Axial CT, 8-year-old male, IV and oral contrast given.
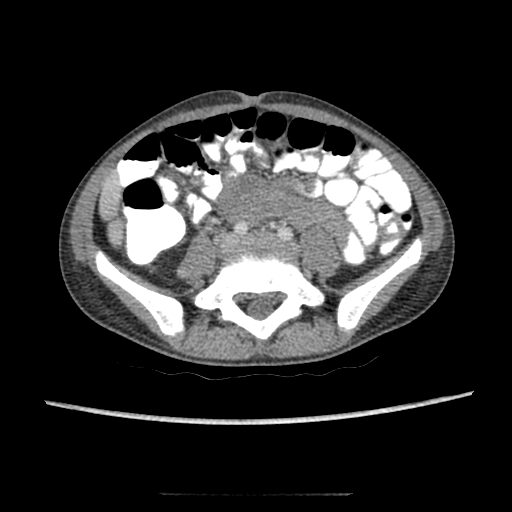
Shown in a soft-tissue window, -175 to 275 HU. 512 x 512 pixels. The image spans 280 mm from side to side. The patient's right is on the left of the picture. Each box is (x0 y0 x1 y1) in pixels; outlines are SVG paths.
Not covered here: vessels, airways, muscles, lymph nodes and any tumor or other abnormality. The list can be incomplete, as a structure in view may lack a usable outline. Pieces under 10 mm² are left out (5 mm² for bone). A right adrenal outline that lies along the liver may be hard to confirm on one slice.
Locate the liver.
Outline M111 171H115L117 173L120 184L118 213L122 219V230L120 238L116 241L110 238L107 229V222L102 219L99 212L100 194L104 183Z.
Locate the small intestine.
Outline M242 131H252L277 156L293 150L350 157L357 142L364 140L395 169L411 193L412 204L406 210L383 214L373 253L363 263L351 266L343 262L334 239L320 225L299 228L272 219H234L217 212L196 223L192 195L210 166L206 146Z.
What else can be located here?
- Large intestine: outline M251 106L346 128L354 134L351 150L336 154L292 147L273 148L250 131L205 143L207 165L185 199V235L179 242L158 252L149 262H134L128 252V214L119 168L125 154L140 138L162 126Z; outline M410 210L412 211V221L406 235L399 245L391 253L384 256L381 255L380 241L384 234L390 216L398 213H405Z
- Bones: outline M99 252H101L119 272L132 281L176 300L182 309V328L173 335L164 333L149 310L142 303L98 271L96 256Z; outline M243 257H256L258 260L275 258L295 267L321 293L323 300L316 305L302 303L297 315L284 320L265 339L224 318L217 307L205 309L198 306L195 303L196 296L215 281L223 268L240 262Z with a hole M278 290L288 296L263 320L246 315L231 299L235 293L242 291L260 293Z; outline M417 239L421 244V253L417 262L396 274L376 293L366 306L355 326L349 329L341 327L338 323V308L342 298L349 292L384 272L397 261Z
- Skin surface: outline M217 90L249 95L286 91L313 96L372 127L418 165L443 199L453 228L451 271L443 290L428 309L405 325L330 359L274 367H214L180 361L106 329L82 311L66 287L59 259L61 222L74 190L109 148L148 120L182 100Z